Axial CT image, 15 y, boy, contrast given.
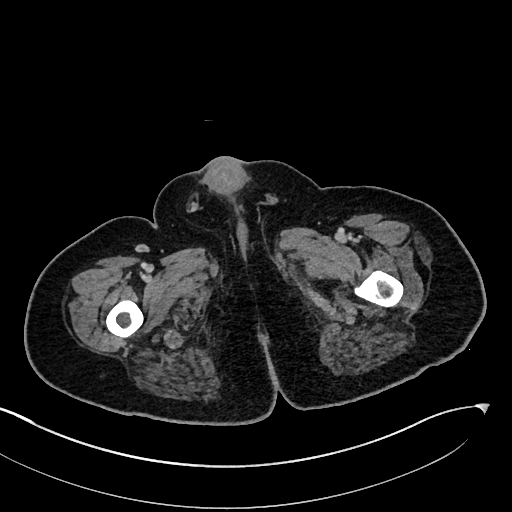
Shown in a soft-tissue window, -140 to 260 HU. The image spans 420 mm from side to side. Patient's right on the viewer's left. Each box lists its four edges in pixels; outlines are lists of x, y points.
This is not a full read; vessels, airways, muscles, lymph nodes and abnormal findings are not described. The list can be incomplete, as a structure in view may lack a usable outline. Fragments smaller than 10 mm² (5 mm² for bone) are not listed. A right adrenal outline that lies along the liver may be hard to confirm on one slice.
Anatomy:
[{"structure": "upper right femur", "location": ["outline (124, 300) (130, 300) (138, 307) (142, 313) (143, 321) (140, 326) (131, 334) (126, 337) (121, 337) (112, 333) (108, 329) (106, 324) (106, 318) (109, 312) (117, 304)"]},
{"structure": "upper left femur", "location": ["outline (377, 270) (390, 275) (399, 281) (403, 287) (403, 291) (399, 300) (393, 305) (380, 305) (356, 294) (354, 290) (355, 288) (358, 288) (374, 271)"]},
{"structure": "body surface (skin)", "location": ["outline (224, 156) (246, 161) (282, 162) (321, 186) (376, 186) (409, 196) (435, 209) (469, 252) (485, 290) (485, 313) (467, 345) (447, 361) (374, 395) (318, 409) (300, 409) (280, 400) (264, 418) (226, 427) (169, 423) (113, 413) (75, 399) (42, 380) (26, 354) (24, 322) (34, 285) (48, 263) (67, 246) (109, 220) (123, 216) (145, 218) (170, 181)"]}]